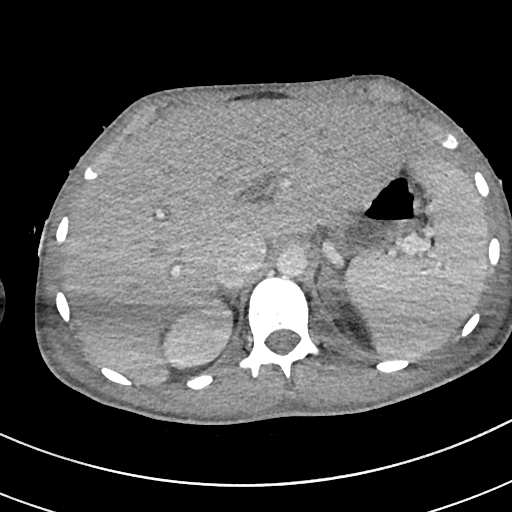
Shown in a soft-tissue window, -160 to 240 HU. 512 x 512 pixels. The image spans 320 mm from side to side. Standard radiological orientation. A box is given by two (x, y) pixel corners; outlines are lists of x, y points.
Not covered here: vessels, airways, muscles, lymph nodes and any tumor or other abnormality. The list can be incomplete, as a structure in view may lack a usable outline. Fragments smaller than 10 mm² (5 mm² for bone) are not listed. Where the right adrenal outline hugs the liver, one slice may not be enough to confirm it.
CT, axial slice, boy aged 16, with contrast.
Anatomy:
The vertebral canal is at outline (278, 330) (287, 330) (293, 338) (293, 347) (285, 353) (278, 353) (274, 351) (269, 345) (270, 336) (275, 331). Liver at outline (302, 100) (363, 100) (398, 104) (410, 112) (424, 135) (453, 159) (430, 152) (410, 153) (375, 189) (363, 207) (335, 226) (318, 224) (304, 234) (274, 238) (261, 261) (237, 288) (180, 313) (162, 333) (160, 351) (168, 373) (161, 382) (150, 385) (98, 364) (88, 353) (72, 314) (65, 285) (65, 264) (74, 218) (114, 155) (146, 122) (171, 108) (206, 103). Spleen: outline (414, 154) (442, 158) (470, 178) (481, 200) (485, 219) (485, 272) (475, 306) (450, 336) (421, 354) (388, 356) (376, 347) (370, 326) (348, 295) (345, 277) (352, 259) (365, 251) (376, 250) (391, 260) (400, 256) (425, 259) (434, 251) (436, 235) (429, 198) (408, 165) (408, 158). Stomach at outline (401, 163) (407, 166) (421, 191) (423, 223) (387, 247) (367, 248) (343, 256) (329, 241) (330, 234) (347, 217) (362, 210). Left adrenal: outline (324, 267) (330, 267) (335, 271) (344, 291) (345, 303) (344, 304) (338, 299) (338, 309) (335, 312) (331, 311) (327, 306) (318, 287) (318, 272) (321, 268). Right kidney at outline (214, 299) (221, 301) (229, 309) (232, 318) (229, 337) (220, 352) (210, 361) (192, 367) (177, 368) (168, 364) (163, 355) (162, 344) (175, 321) (185, 312). Bone at (56, 217)-(68, 241); outline (59, 292) (63, 294) (67, 302) (69, 309) (69, 316) (67, 320) (63, 318) (56, 304) (56, 297); (85, 168)-(96, 179); (102, 368)-(130, 384); outline (202, 375) (209, 375) (212, 379) (206, 386) (199, 389) (194, 389) (187, 384) (190, 380); outline (284, 276) (303, 294) (307, 306) (308, 335) (317, 351) (308, 352) (302, 358) (294, 360) (290, 364) (289, 376) (279, 364) (273, 362) (261, 363) (254, 376) (250, 367) (240, 365) (250, 355) (254, 346) (248, 317) (250, 298) (262, 281) with a hole (279, 328) (289, 328) (301, 336) (299, 343) (284, 356) (272, 352) (263, 342) (270, 332); outline (394, 360) (405, 360) (407, 361) (407, 364) (401, 369) (391, 372) (382, 371) (377, 367) (378, 364) (384, 361); (443, 135)-(457, 148); (462, 314)-(479, 335); (475, 172)-(488, 196); (488, 239)-(499, 264). The body surface (skin) is at (1, 289)-(4, 313); outline (357, 74) (395, 78) (427, 99) (466, 133) (501, 182) (511, 211) (511, 334) (497, 353) (459, 379) (381, 409) (351, 415) (276, 417) (223, 426) (188, 425) (142, 417) (97, 402) (62, 382) (44, 361) (34, 326) (40, 231) (68, 173) (104, 129) (131, 104) (162, 90) (217, 84) (306, 82).